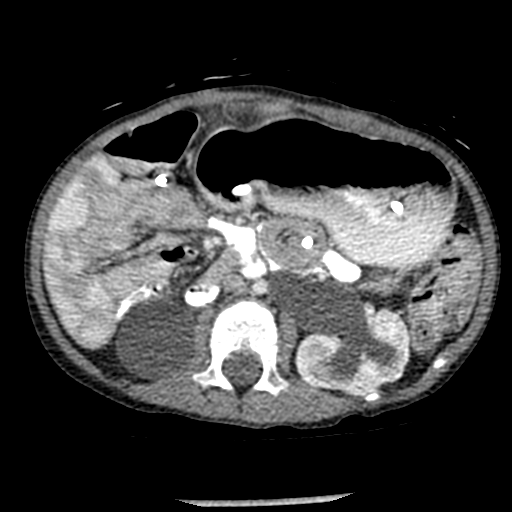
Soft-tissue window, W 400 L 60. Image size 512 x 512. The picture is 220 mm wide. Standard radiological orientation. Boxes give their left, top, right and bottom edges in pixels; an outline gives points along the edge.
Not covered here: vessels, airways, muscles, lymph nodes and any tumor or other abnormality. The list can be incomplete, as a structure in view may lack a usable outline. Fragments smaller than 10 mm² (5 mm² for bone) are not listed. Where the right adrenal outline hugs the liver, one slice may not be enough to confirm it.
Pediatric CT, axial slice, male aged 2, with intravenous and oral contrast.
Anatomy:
Spinal canal: left=221, top=351, right=263, bottom=385
Liver: left=227, top=102, right=294, bottom=117
Stomach: outline (286, 114) (307, 116) (356, 132) (416, 144) (437, 153) (449, 167) (457, 185) (455, 210) (438, 253) (426, 265) (413, 271) (382, 269) (347, 256) (324, 227) (313, 219) (275, 211) (260, 204) (226, 209) (205, 200) (194, 183) (193, 161) (206, 136) (217, 128) (249, 128)
Small intestine: outline (95, 152) (102, 153) (116, 172) (132, 179) (142, 179) (154, 170) (174, 171) (205, 206) (236, 224) (250, 224) (264, 213) (315, 222) (344, 256) (370, 268) (404, 274) (408, 277) (406, 285) (397, 295) (383, 296) (365, 293) (325, 273) (301, 274) (271, 269) (261, 276) (249, 278) (233, 271) (223, 278) (216, 298) (209, 305) (196, 307) (185, 300) (185, 293) (221, 253) (225, 239) (211, 229) (158, 229) (99, 261) (95, 268) (99, 270) (161, 247) (180, 244) (198, 250) (197, 258) (192, 262) (178, 263) (173, 268) (163, 285) (164, 295) (132, 303) (103, 346) (86, 349) (69, 336) (52, 308) (44, 284) (41, 250) (46, 224) (58, 195) (81, 163)
Large intestine: outline (181, 109) (197, 112) (201, 121) (193, 141) (175, 167) (154, 168) (140, 177) (134, 177) (116, 169) (100, 150) (103, 144) (118, 134); outline (457, 219) (467, 223) (479, 239) (483, 266) (481, 286) (467, 324) (461, 331) (446, 336) (425, 363) (411, 347) (405, 293) (442, 252)
Right kidney: outline (155, 298) (185, 303) (196, 314) (194, 357) (190, 367) (180, 376) (159, 381) (143, 379) (126, 371) (116, 358) (113, 348) (114, 333) (127, 310)
Left kidney: outline (382, 308) (402, 317) (409, 334) (407, 363) (397, 379) (379, 385) (364, 395) (355, 395) (316, 387) (299, 374) (295, 364) (296, 349) (311, 334) (335, 336) (340, 340) (340, 346) (331, 358) (331, 367) (341, 376) (347, 375) (365, 360) (376, 363) (388, 360) (394, 352) (373, 336) (368, 324)
Bones: outline (241, 301) (264, 307) (273, 318) (277, 334) (276, 373) (287, 384) (276, 394) (254, 388) (262, 376) (263, 364) (260, 355) (243, 342) (221, 362) (221, 373) (230, 384) (230, 389) (212, 384) (203, 385) (193, 377) (206, 371) (211, 364) (210, 341) (219, 314); left=368, top=392, right=378, bottom=399; left=436, top=359, right=444, bottom=365
Skin surface: outline (228, 83) (270, 84) (383, 114) (448, 146) (478, 182) (491, 209) (499, 237) (497, 294) (487, 325) (473, 350) (456, 372) (430, 395) (393, 411) (348, 419) (320, 429) (247, 429) (127, 407) (75, 380) (45, 349) (27, 304) (24, 248) (32, 210) (51, 174) (80, 143) (112, 122) (174, 96)